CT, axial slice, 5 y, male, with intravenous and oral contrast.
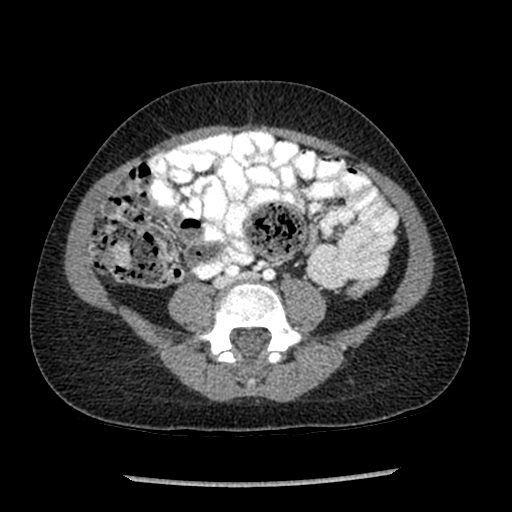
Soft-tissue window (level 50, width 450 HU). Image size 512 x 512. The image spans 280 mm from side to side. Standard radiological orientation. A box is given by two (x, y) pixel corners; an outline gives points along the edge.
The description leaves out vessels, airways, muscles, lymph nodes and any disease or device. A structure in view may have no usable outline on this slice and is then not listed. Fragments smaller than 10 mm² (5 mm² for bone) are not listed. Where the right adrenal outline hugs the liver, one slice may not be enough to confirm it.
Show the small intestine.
Outline (253, 130) (266, 130) (277, 140) (295, 142) (324, 155) (341, 157) (375, 183) (398, 215) (386, 272) (381, 276) (351, 279) (337, 288) (317, 284) (307, 274) (306, 262) (321, 243) (333, 241) (330, 237) (322, 237) (318, 221) (320, 214) (308, 215) (289, 201) (264, 199) (246, 214) (241, 225) (243, 242) (254, 256) (251, 262) (230, 264) (210, 275) (165, 286) (116, 281) (103, 243) (101, 206) (121, 177) (139, 162) (170, 148) (216, 134).
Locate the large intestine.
Outline (97, 224) (100, 224) (102, 230) (100, 241) (107, 262) (107, 269) (109, 272) (109, 275) (107, 277) (104, 277) (99, 273) (90, 262) (88, 241) (92, 229); outline (272, 201) (294, 206) (308, 222) (315, 225) (318, 239) (309, 252) (298, 252) (289, 259) (278, 261) (261, 256) (248, 245) (244, 235) (244, 227) (249, 214) (259, 205); outline (373, 277) (376, 277) (379, 280) (379, 282) (374, 288) (358, 297) (348, 295) (347, 290) (351, 284).
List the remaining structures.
- Bones: outline (236, 286) (260, 286) (274, 292) (284, 311) (285, 320) (300, 336) (297, 342) (278, 352) (280, 356) (275, 362) (269, 360) (272, 353) (268, 349) (271, 332) (266, 327) (241, 326) (231, 330) (229, 334) (231, 347) (228, 350) (233, 355) (232, 362) (220, 361) (218, 359) (220, 355) (212, 352) (210, 341) (201, 337) (212, 331) (216, 323) (216, 313) (221, 309) (223, 299)
- Skin surface: outline (221, 80) (289, 81) (328, 92) (372, 121) (414, 173) (439, 215) (453, 247) (469, 313) (469, 335) (461, 365) (449, 385) (428, 404) (381, 423) (349, 429) (141, 431) (102, 423) (77, 411) (63, 401) (45, 380) (30, 339) (30, 303) (42, 248) (62, 202) (100, 146) (133, 113) (172, 90)